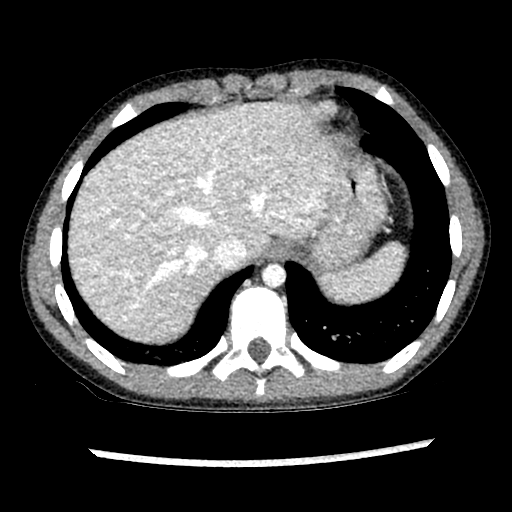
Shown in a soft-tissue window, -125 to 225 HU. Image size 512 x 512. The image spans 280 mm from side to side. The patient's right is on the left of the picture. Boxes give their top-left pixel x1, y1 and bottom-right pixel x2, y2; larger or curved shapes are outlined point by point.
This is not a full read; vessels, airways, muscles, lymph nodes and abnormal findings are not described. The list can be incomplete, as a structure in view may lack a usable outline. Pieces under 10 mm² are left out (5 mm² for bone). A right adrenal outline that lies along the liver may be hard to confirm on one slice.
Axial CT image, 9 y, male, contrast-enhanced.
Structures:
- Spinal canal: x1=247 y1=336 x2=271 y2=361
- Right lung: outline [64, 260, 66, 260, 69, 277, 73, 287, 85, 308, 101, 325, 112, 334, 127, 343, 136, 344, 141, 348, 140, 349, 132, 351, 130, 346, 127, 344, 125, 346, 126, 355, 120, 356, 105, 347, 87, 331, 81, 323, 72, 304, 70, 296, 66, 290, 64, 276, 62, 274]; outline [169, 102, 179, 103, 184, 107, 176, 113, 156, 121, 126, 137, 103, 154, 88, 169, 85, 168, 87, 162, 96, 149, 113, 131, 123, 124, 138, 117, 150, 108, 159, 104, 167, 104]; outline [247, 269, 250, 269, 249, 274, 235, 288, 229, 299, 225, 326, 215, 344, 198, 357, 193, 357, 178, 348, 176, 346, 177, 344, 182, 341, 194, 327, 202, 308, 212, 293, 223, 282]; 14.9 cm²
- Left lung: outline [341, 88, 352, 88, 376, 99, 407, 123, 427, 153, 443, 188, 447, 207, 451, 258, 433, 314, 408, 343, 376, 361, 338, 359, 308, 346, 292, 324, 288, 308, 286, 265, 289, 262, 300, 266, 309, 275, 326, 304, 339, 310, 349, 310, 369, 306, 391, 294, 402, 281, 412, 257, 416, 211, 410, 186, 393, 163, 365, 147, 366, 139, 372, 134, 363, 127, 354, 106, 340, 92] with a hole [337, 332, 342, 335, 333, 342, 329, 335]; 47.0 cm²
- Heart: outline [321, 98, 328, 98, 335, 104, 339, 112, 342, 125, 356, 135, 354, 145, 351, 149, 339, 152, 335, 151, 320, 121, 308, 107, 308, 104, 311, 101]; 3.9 cm²
- Esophagus: x1=266 y1=241 x2=290 y2=260; 1.2 cm²
- Liver: outline [268, 100, 292, 101, 306, 108, 318, 122, 333, 150, 335, 176, 329, 203, 317, 231, 307, 240, 275, 239, 267, 244, 259, 257, 222, 274, 188, 326, 173, 339, 147, 343, 119, 334, 91, 309, 71, 273, 70, 224, 86, 178, 107, 154, 160, 122, 196, 110]; 129.7 cm²
- Spleen: outline [389, 241, 402, 242, 408, 247, 408, 252, 401, 273, 386, 292, 374, 299, 358, 303, 336, 303, 325, 296, 318, 284, 318, 276, 355, 265, 369, 258]; 9.9 cm²
- Stomach: outline [355, 147, 377, 172, 385, 198, 385, 219, 356, 262, 320, 271, 310, 263, 304, 251, 318, 233, 328, 212, 338, 156]; 18.0 cm²
- Bones: x1=49 y1=227 x2=61 y2=266; outline [57, 284, 59, 284, 63, 288, 73, 310, 74, 319, 70, 324, 62, 314, 55, 298, 55, 287]; outline [79, 161, 82, 164, 79, 177, 71, 192, 64, 200, 62, 198, 63, 182, 69, 171]; outline [87, 339, 94, 341, 109, 352, 119, 362, 124, 372, 117, 372, 98, 359, 88, 348, 86, 343]; x1=112 y1=104 x2=136 y2=126; outline [222, 337, 225, 339, 227, 347, 223, 351, 212, 357, 194, 374, 177, 377, 171, 376, 168, 373, 168, 369, 171, 367, 192, 360, 196, 360, 206, 355, 218, 344]; outline [256, 287, 270, 290, 284, 303, 286, 329, 284, 345, 301, 366, 303, 373, 296, 376, 278, 364, 263, 368, 262, 365, 271, 351, 271, 345, 263, 337, 257, 336, 249, 341, 247, 352, 258, 368, 250, 370, 239, 367, 222, 381, 213, 370, 233, 348, 231, 339, 233, 303, 243, 291]; x1=256 y1=380 x2=264 y2=394; outline [294, 333, 305, 346, 312, 351, 337, 362, 339, 367, 336, 370, 322, 370, 314, 367, 307, 359, 291, 346, 290, 340]; x1=375 y1=87 x2=392 y2=103; outline [413, 342, 419, 342, 420, 345, 412, 357, 396, 370, 389, 373, 385, 372, 383, 370, 385, 365, 397, 353]; outline [429, 145, 432, 145, 439, 152, 447, 166, 449, 172, 449, 182, 447, 184, 443, 183, 432, 163, 428, 151]; outline [450, 280, 454, 282, 454, 292, 447, 310, 443, 317, 440, 320, 438, 320, 436, 318, 438, 304, 444, 289]; x1=449 y1=216 x2=462 y2=256
- Skin surface: outline [312, 58, 364, 64, 397, 80, 440, 124, 473, 173, 487, 207, 490, 245, 477, 298, 458, 334, 431, 364, 398, 391, 380, 399, 326, 409, 257, 413, 162, 409, 124, 401, 83, 379, 48, 347, 37, 332, 26, 309, 20, 281, 22, 244, 30, 215, 68, 146, 101, 106, 124, 89, 148, 78, 191, 68, 258, 68]